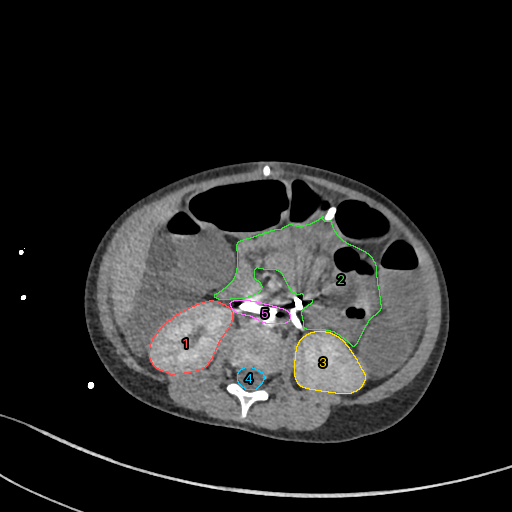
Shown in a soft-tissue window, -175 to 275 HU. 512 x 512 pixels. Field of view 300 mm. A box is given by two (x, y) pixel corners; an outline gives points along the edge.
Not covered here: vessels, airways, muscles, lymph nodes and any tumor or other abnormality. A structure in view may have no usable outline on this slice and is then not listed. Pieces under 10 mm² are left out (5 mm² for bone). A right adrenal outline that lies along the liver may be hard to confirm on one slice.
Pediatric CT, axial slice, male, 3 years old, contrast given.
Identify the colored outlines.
1: right kidney
2: small intestine
3: left kidney
4: spinal canal
5: duodenum
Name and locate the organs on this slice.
Spinal canal: outline (244, 367) (252, 367) (263, 373) (264, 379) (256, 389) (245, 389) (238, 383) (237, 373) (240, 369)
Liver: outline (168, 201) (173, 203) (173, 208) (153, 229) (147, 239) (133, 302) (124, 321) (119, 322) (113, 315) (111, 289) (112, 270) (118, 250) (127, 235) (140, 220)
Gallbladder: outline (158, 231) (167, 234) (173, 240) (179, 260) (179, 267) (172, 272) (151, 274) (146, 272) (144, 267) (150, 242) (153, 236)
Duodenum: outline (233, 300) (250, 300) (283, 308) (289, 312) (290, 319) (285, 323) (265, 323) (249, 315) (235, 312) (231, 308) (229, 303)
Small intestine: outline (322, 216) (325, 221) (331, 221) (344, 241) (368, 253) (376, 265) (381, 308) (368, 321) (354, 346) (333, 331) (304, 328) (301, 311) (312, 300) (292, 292) (282, 274) (275, 269) (257, 267) (254, 270) (254, 277) (262, 287) (253, 295) (230, 299) (214, 297) (235, 275) (238, 241) (288, 224) (309, 224)
Large intestine: outline (294, 176) (314, 183) (333, 200) (354, 197) (372, 203) (413, 243) (421, 263) (427, 311) (421, 336) (405, 362) (389, 375) (373, 379) (360, 360) (358, 344) (371, 320) (383, 310) (378, 257) (387, 240) (357, 243) (343, 238) (333, 222) (335, 205) (304, 224) (287, 222) (244, 238) (226, 234) (235, 257) (231, 279) (213, 293) (170, 315) (151, 335) (146, 355) (134, 355) (118, 325) (129, 319) (144, 274) (160, 277) (181, 269) (176, 241) (161, 225) (182, 200) (215, 184)
Right kidney: outline (209, 300) (228, 306) (232, 311) (232, 320) (208, 364) (196, 371) (175, 374) (156, 368) (150, 360) (149, 347) (157, 331) (179, 312)
Left kidney: outline (314, 331) (330, 332) (342, 339) (349, 347) (365, 374) (365, 380) (359, 389) (351, 393) (335, 393) (305, 388) (297, 383) (294, 376) (296, 346) (303, 336)
Skeleton: outline (231, 384) (236, 384) (246, 392) (262, 390) (267, 394) (267, 397) (265, 399) (259, 399) (254, 401) (249, 406) (245, 414) (243, 414) (242, 404) (239, 398) (228, 390) (228, 387)
Outer skin contour: outline (254, 161) (312, 166) (341, 174) (375, 190) (415, 224) (441, 266) (449, 303) (447, 338) (441, 359) (417, 403) (400, 420) (381, 431) (340, 443) (313, 445) (278, 441) (240, 429) (188, 421) (152, 407) (130, 394) (108, 372) (94, 348) (84, 311) (86, 277) (94, 252) (111, 224) (135, 202) (176, 180) (212, 168)